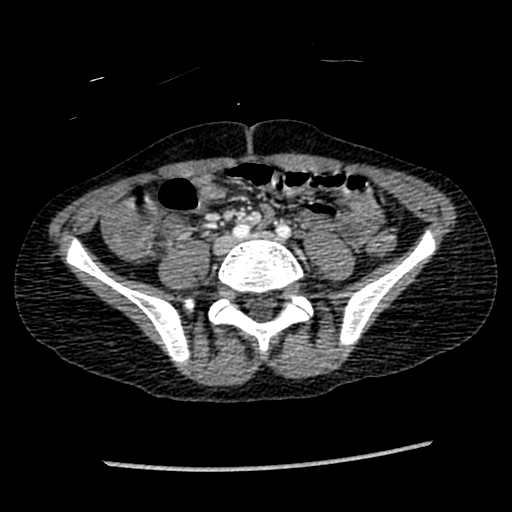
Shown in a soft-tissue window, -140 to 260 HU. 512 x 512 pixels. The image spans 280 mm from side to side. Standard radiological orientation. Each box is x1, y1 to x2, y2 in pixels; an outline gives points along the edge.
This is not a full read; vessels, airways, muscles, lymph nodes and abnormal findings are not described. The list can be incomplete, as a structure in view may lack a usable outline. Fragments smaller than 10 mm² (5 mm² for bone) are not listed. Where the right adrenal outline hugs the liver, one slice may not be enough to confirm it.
Axial CT image, boy, 10 years old, with intravenous contrast.
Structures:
- Small intestine: outline [245, 160, 298, 171, 342, 171, 361, 175, 382, 195, 386, 224, 354, 248, 334, 232, 300, 227, 294, 217, 292, 201, 260, 191, 235, 190, 194, 218, 185, 235, 162, 248, 157, 246, 159, 214, 154, 188, 158, 181, 211, 174]
- Large intestine: outline [137, 185, 144, 187, 157, 212, 158, 223, 150, 256, 137, 262, 128, 262, 120, 258, 105, 242, 100, 229, 100, 216, 108, 206]; outline [387, 229, 393, 230, 397, 235, 395, 249, 392, 252, 384, 255, 372, 255, 368, 253, 364, 248, 366, 241, 374, 234]
- Bones: outline [74, 239, 96, 266, 115, 282, 131, 290, 163, 300, 176, 311, 188, 352, 183, 361, 177, 361, 171, 356, 153, 322, 137, 304, 107, 283, 72, 265, 67, 260, 69, 247]; outline [296, 296, 301, 296, 309, 302, 312, 313, 306, 320, 293, 322, 271, 335, 268, 340, 267, 348, 264, 351, 260, 349, 259, 342, 254, 335, 244, 331, 237, 325, 232, 323, 216, 324, 209, 319, 208, 313, 211, 306, 220, 299, 226, 299, 240, 313, 249, 319, 261, 324, 267, 323, 278, 319, 287, 305]; outline [251, 240, 266, 240, 283, 246, 294, 257, 301, 268, 302, 275, 285, 286, 259, 292, 238, 290, 221, 281, 218, 273, 226, 257, 238, 244]; outline [428, 231, 432, 235, 434, 249, 404, 273, 386, 291, 369, 315, 357, 338, 349, 344, 344, 343, 341, 340, 341, 329, 345, 317, 345, 309, 353, 295, 397, 267, 413, 252]
- Skin surface: outline [276, 119, 305, 122, 339, 138, 429, 168, 449, 178, 464, 192, 483, 222, 497, 268, 491, 310, 469, 339, 412, 368, 352, 382, 317, 396, 213, 403, 169, 400, 95, 375, 65, 361, 31, 335, 16, 306, 14, 275, 28, 229, 51, 199, 179, 130, 209, 122, 255, 123]